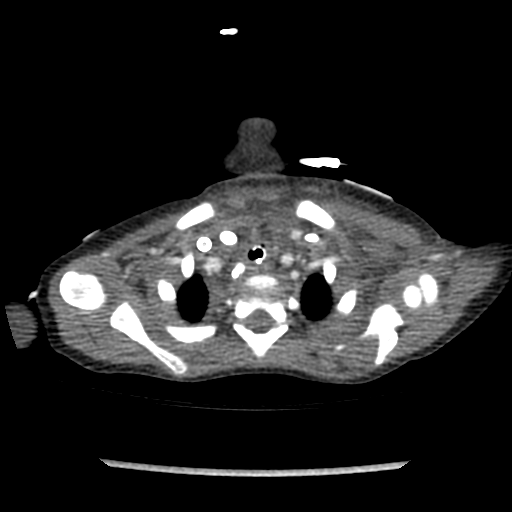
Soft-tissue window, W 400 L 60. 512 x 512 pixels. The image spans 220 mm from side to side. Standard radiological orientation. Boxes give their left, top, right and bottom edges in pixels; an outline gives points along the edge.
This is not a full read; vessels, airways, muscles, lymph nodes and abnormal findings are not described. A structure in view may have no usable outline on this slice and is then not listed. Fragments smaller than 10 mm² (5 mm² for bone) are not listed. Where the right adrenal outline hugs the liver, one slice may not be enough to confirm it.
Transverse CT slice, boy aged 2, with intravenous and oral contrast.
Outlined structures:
The spinal canal is at left=246, top=309, right=273, bottom=332. Left lung: left=302, top=275, right=329, bottom=319. Esophagus at left=230, top=260, right=246, bottom=280. Bones at left=60, top=271, right=104, bottom=309; outline (125, 302) (137, 316) (148, 338) (159, 348) (177, 357) (183, 363) (185, 369) (182, 372) (176, 372) (143, 344) (132, 339) (127, 334) (111, 325) (110, 318) (112, 314) (120, 305); left=158, top=280, right=175, bottom=301; left=167, top=326, right=214, bottom=342; left=176, top=203, right=213, bottom=229; left=180, top=253, right=193, bottom=277; outline (253, 298) (258, 298) (263, 302) (267, 301) (269, 303) (281, 303) (285, 312) (285, 320) (282, 323) (286, 324) (287, 326) (287, 329) (260, 356) (254, 352) (247, 342) (236, 331) (234, 324) (240, 324) (255, 334) (264, 334) (272, 328) (276, 328) (279, 324) (262, 307) (255, 308) (243, 318) (239, 318) (235, 314) (236, 304) (239, 300) (248, 302); left=247, top=276, right=276, bottom=288; outline (304, 201) (310, 201) (324, 210) (333, 220) (333, 225) (328, 229) (308, 219) (300, 217) (296, 213) (296, 211) (300, 203); left=323, top=258, right=335, bottom=282; left=337, top=290, right=355, bottom=313; outline (385, 304) (389, 304) (395, 309) (395, 311) (401, 318) (402, 323) (394, 328) (397, 334) (397, 341) (395, 345) (385, 355) (384, 359) (380, 363) (376, 363) (375, 361) (378, 354) (379, 338) (376, 334) (364, 334) (370, 323) (371, 317) (376, 309); left=403, top=274, right=437, bottom=307. Skin surface at outline (251, 119) (264, 120) (273, 127) (275, 142) (290, 164) (286, 172) (292, 176) (337, 176) (358, 182) (393, 198) (453, 240) (469, 244) (510, 245) (510, 287) (473, 323) (442, 347) (359, 385) (332, 385) (270, 374) (180, 383) (140, 375) (91, 371) (55, 350) (41, 333) (28, 346) (22, 348) (17, 345) (8, 308) (20, 305) (29, 311) (34, 309) (32, 294) (44, 271) (57, 258) (107, 225) (189, 196) (228, 178) (230, 174) (223, 165) (224, 157) (235, 145) (239, 127).